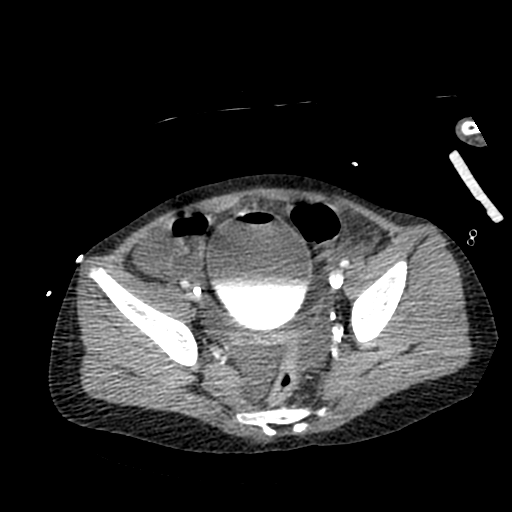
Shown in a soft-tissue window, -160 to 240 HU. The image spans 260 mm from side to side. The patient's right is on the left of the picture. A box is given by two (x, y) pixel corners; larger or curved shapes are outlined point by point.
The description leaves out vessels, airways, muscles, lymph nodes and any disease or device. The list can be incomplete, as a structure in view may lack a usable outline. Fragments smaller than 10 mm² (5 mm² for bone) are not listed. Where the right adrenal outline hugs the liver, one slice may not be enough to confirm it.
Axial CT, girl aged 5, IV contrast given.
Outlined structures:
| Organ or tissue | Where |
|---|---|
| Large intestine | (170, 208)-(213, 278); (286, 200)-(342, 247) |
| Urinary bladder | outline (261, 210) (281, 218) (305, 244) (310, 257) (309, 282) (299, 308) (288, 321) (269, 330) (250, 328) (229, 312) (212, 285) (206, 264) (210, 237) (224, 221) (243, 212) |
| Rectum | outline (288, 353) (291, 353) (295, 360) (299, 385) (294, 394) (287, 401) (276, 405) (268, 405) (265, 402) (266, 398) |
| Bones | outline (100, 268) (134, 297) (180, 321) (188, 328) (197, 348) (196, 359) (192, 365) (184, 365) (171, 359) (148, 335) (136, 325) (131, 324) (132, 322) (90, 276) (93, 271); outline (281, 409) (301, 409) (307, 410) (308, 413) (298, 420) (289, 423) (267, 422) (265, 424) (275, 432) (271, 435) (267, 434) (260, 425) (245, 423) (243, 421) (240, 421) (237, 417) (238, 414) (250, 414) (257, 412) (275, 411); (294, 423)-(306, 431); outline (400, 261) (405, 262) (406, 265) (405, 282) (394, 312) (373, 339) (360, 342) (355, 336) (351, 323) (353, 304) (374, 282) |
| Skin surface | outline (254, 174) (295, 174) (322, 180) (387, 208) (422, 218) (452, 238) (473, 267) (495, 323) (493, 348) (475, 386) (456, 403) (385, 435) (342, 445) (315, 445) (263, 453) (184, 451) (92, 429) (67, 419) (52, 399) (48, 364) (58, 313) (78, 261) (95, 244) (177, 194) (212, 182) |